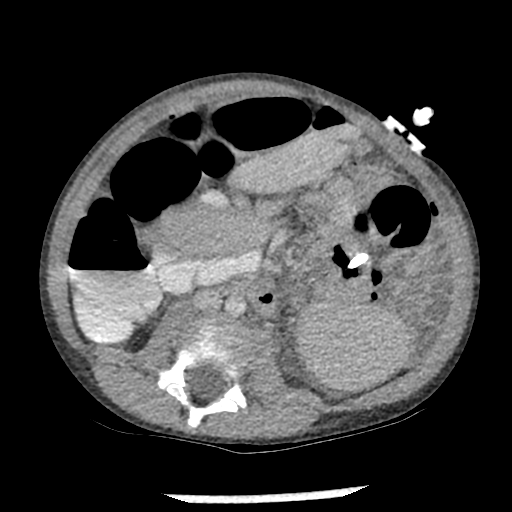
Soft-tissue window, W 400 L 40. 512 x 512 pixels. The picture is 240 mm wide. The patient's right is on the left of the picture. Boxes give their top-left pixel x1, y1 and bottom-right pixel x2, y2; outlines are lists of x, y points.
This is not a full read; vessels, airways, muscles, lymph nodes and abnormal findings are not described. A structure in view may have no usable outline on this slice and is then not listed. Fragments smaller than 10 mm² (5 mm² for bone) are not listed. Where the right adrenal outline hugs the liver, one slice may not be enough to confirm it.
Axial CT, male, 5 years old, contrast-enhanced.
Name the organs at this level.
Large intestine, small intestine, liver and duodenum.
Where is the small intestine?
Outline [157, 244, 178, 257, 190, 260, 225, 258, 259, 249, 261, 250, 261, 265, 249, 273, 215, 283, 202, 284, 184, 293, 171, 294, 165, 290, 160, 282, 152, 259, 152, 248]; outline [360, 137, 373, 143, 365, 154, 365, 160, 371, 166, 408, 180, 424, 191, 439, 208, 451, 237, 455, 259, 451, 305, 429, 352, 408, 366, 417, 337, 412, 326, 397, 313, 378, 305, 345, 299, 319, 298, 299, 309, 289, 305, 288, 293, 309, 274, 304, 256, 315, 237, 314, 213, 309, 208, 297, 202, 290, 203, 277, 215, 267, 217, 200, 197, 208, 189, 217, 190, 228, 198, 242, 192, 253, 203, 258, 199, 274, 200, 318, 191, 325, 178, 337, 172, 342, 163, 352, 156, 352, 145]; x1=311 y1=104 x2=347 y2=130.
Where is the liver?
Outline [343, 125, 353, 125, 360, 132, 351, 141, 345, 157, 319, 177, 297, 187, 275, 191, 248, 190, 228, 183, 232, 172, 245, 162, 308, 134].
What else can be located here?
Large intestine: outline [270, 94, 305, 100, 312, 109, 309, 127, 285, 143, 241, 157, 228, 174, 208, 181, 199, 198, 272, 220, 278, 224, 273, 233, 252, 249, 209, 258, 184, 257, 159, 242, 150, 244, 146, 251, 163, 290, 159, 304, 126, 340, 108, 343, 86, 337, 75, 313, 67, 272, 68, 247, 79, 218, 89, 204, 105, 191, 108, 174, 119, 157, 131, 146, 159, 133, 180, 114, 196, 110, 205, 119, 208, 110, 222, 102]; outline [319, 301, 362, 304, 394, 314, 413, 332, 414, 345, 409, 359, 389, 378, 367, 389, 344, 392, 320, 384, 302, 365, 294, 341, 299, 313, 309, 304]
Duodenum: x1=247 y1=290 x2=276 y2=316
Bones: outline [183, 351, 192, 352, 195, 354, 193, 361, 183, 370, 183, 391, 185, 394, 185, 402, 182, 402, 159, 385, 160, 375, 163, 372, 169, 370, 175, 364, 181, 352]; outline [235, 386, 239, 388, 245, 400, 244, 405, 234, 411, 217, 411, 212, 413, 206, 413, 200, 418, 198, 423, 194, 426, 192, 426, 189, 423, 191, 408, 206, 408, 219, 401, 231, 388]; x1=199 y1=343 x2=213 y2=356
Skin surface: outline [240, 72, 271, 74, 303, 82, 382, 116, 383, 125, 392, 136, 400, 138, 417, 156, 430, 157, 445, 172, 465, 204, 473, 224, 480, 264, 473, 324, 459, 358, 444, 381, 423, 402, 402, 415, 364, 429, 299, 443, 208, 445, 173, 439, 140, 428, 106, 408, 78, 381, 54, 345, 41, 306, 40, 257, 50, 216, 75, 168, 118, 120, 152, 96, 197, 78]